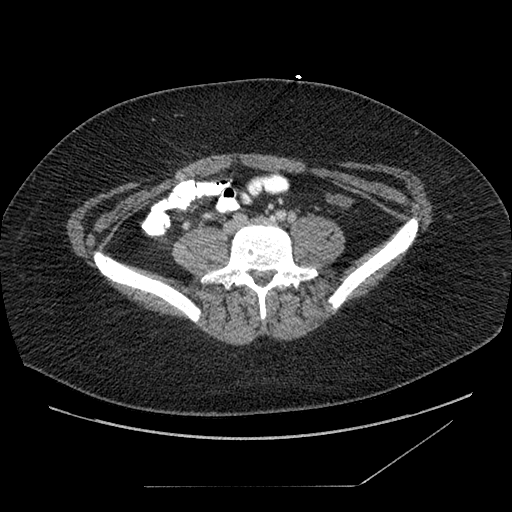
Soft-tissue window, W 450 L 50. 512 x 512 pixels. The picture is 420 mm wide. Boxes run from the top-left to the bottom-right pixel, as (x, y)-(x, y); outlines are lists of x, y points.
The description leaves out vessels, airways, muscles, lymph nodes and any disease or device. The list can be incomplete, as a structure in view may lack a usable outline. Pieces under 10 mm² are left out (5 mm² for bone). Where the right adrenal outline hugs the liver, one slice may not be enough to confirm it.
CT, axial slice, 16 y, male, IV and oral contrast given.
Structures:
The small intestine is at outline (272, 174) (286, 178) (288, 188) (285, 191) (256, 196) (243, 206) (227, 212) (220, 210) (219, 200) (216, 197) (189, 201) (171, 209) (166, 214) (170, 228) (160, 236) (152, 235) (140, 226) (150, 210) (182, 181) (240, 179). Large intestine at outline (328, 193) (341, 194) (349, 198) (351, 201) (343, 207) (333, 206) (329, 204) (325, 199) (325, 196). Bones at outline (97, 253) (134, 272) (154, 280) (158, 280) (176, 290) (198, 309) (198, 318) (196, 320) (191, 319) (177, 307) (158, 295) (111, 279) (97, 266) (94, 259); outline (266, 225) (285, 232) (289, 238) (293, 262) (300, 268) (313, 269) (316, 274) (301, 280) (296, 285) (272, 287) (265, 296) (265, 315) (262, 317) (258, 295) (247, 285) (233, 283) (227, 286) (222, 281) (206, 281) (203, 278) (208, 273) (227, 265) (232, 251) (232, 241) (241, 228) with a hole (250, 269) (259, 271) (272, 269) (275, 273) (272, 280) (261, 287) (248, 274); outline (411, 220) (414, 220) (417, 223) (417, 229) (408, 246) (366, 277) (346, 296) (339, 305) (334, 306) (330, 302) (330, 299) (347, 277) (390, 242). The skin surface is at outline (250, 78) (299, 79) (362, 94) (431, 130) (475, 165) (497, 193) (510, 222) (510, 290) (494, 337) (459, 361) (378, 397) (326, 409) (247, 417) (175, 417) (126, 409) (88, 397) (29, 367) (12, 332) (1, 290) (0, 271) (1, 221) (29, 174) (68, 133) (111, 106) (161, 90).